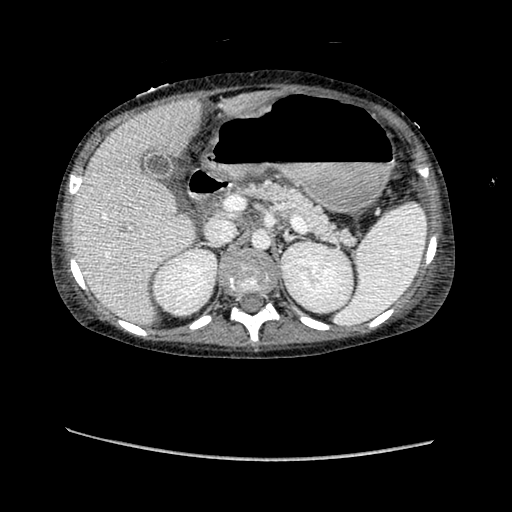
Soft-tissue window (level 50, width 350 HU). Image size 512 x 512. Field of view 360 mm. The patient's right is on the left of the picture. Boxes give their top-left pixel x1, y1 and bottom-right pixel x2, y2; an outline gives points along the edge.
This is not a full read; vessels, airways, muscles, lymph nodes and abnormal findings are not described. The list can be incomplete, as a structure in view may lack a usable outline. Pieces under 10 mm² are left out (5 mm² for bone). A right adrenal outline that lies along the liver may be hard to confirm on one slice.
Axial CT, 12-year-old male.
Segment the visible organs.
Liver: outline [191, 98, 201, 100, 203, 109, 197, 131, 185, 150, 173, 157, 164, 151, 150, 149, 141, 157, 143, 171, 171, 192, 176, 211, 190, 216, 195, 230, 193, 243, 167, 257, 150, 276, 147, 291, 156, 320, 152, 324, 141, 325, 106, 308, 88, 285, 74, 246, 74, 201, 92, 156, 115, 129, 138, 114]; outline [261, 90, 282, 90, 282, 92, 257, 109, 246, 113, 227, 113, 222, 111, 218, 105, 219, 102, 225, 98]
Gallbladder: x1=143 y1=151 x2=172 y2=179
Right kidney: outline [195, 248, 205, 248, 215, 254, 217, 259, 215, 285, 209, 299, 201, 308, 186, 317, 178, 317, 166, 311, 155, 300, 152, 291, 153, 279, 156, 271, 165, 262]
Duodenum: x1=186 y1=168 x2=232 y2=201
Stomach: outline [291, 92, 328, 96, 364, 106, 375, 114, 388, 132, 395, 151, 394, 166, 384, 190, 367, 208, 349, 214, 332, 211, 273, 168, 230, 179, 201, 163, 201, 154, 220, 121, 254, 113]
Pancreas: outline [266, 180, 287, 186, 303, 194, 318, 205, 335, 224, 349, 230, 357, 240, 357, 244, 350, 248, 333, 245, 315, 235, 305, 219, 301, 217, 284, 217, 255, 197, 236, 193, 238, 189, 248, 184]
Spinal canal: x1=239 y1=293 x2=262 y2=311
Left kidney: outline [304, 240, 340, 250, 351, 263, 353, 274, 351, 295, 343, 306, 333, 312, 321, 314, 305, 308, 291, 296, 284, 284, 280, 268, 281, 256, 290, 245]
Left adrenal gland: x1=281 y1=229 x2=304 y2=241
Spleen: outline [409, 200, 420, 205, 426, 220, 425, 244, 413, 279, 404, 292, 377, 315, 356, 324, 337, 325, 334, 317, 356, 292, 358, 269, 355, 254, 359, 243, 378, 220]
Bones: x1=69 y1=175 x2=81 y2=193; outline [72, 260, 77, 264, 80, 269, 85, 287, 82, 287, 78, 283, 71, 271]; outline [121, 320, 141, 328, 145, 332, 145, 335, 136, 334, 127, 330, 120, 325, 119, 322]; x1=190 y1=315 x2=210 y2=329; outline [269, 303, 275, 310, 278, 317, 276, 319, 272, 318, 262, 322, 257, 330, 257, 339, 254, 341, 251, 338, 246, 326, 240, 321, 237, 321, 232, 318, 232, 309, 236, 308, 238, 311, 250, 316, 254, 316, 263, 310]; outline [303, 317, 311, 318, 313, 320, 325, 324, 328, 327, 324, 330, 312, 328, 306, 325, 301, 320]; x1=370 y1=310 x2=392 y2=326; x1=419 y1=168 x2=427 y2=176; x1=426 y1=237 x2=436 y2=262
Skin surface: outline [272, 68, 310, 72, 364, 88, 392, 103, 418, 127, 441, 170, 453, 226, 453, 278, 439, 309, 422, 325, 391, 337, 318, 355, 267, 359, 163, 353, 118, 341, 82, 325, 58, 292, 50, 257, 58, 191, 81, 139, 106, 113, 156, 86, 224, 72, 250, 73]